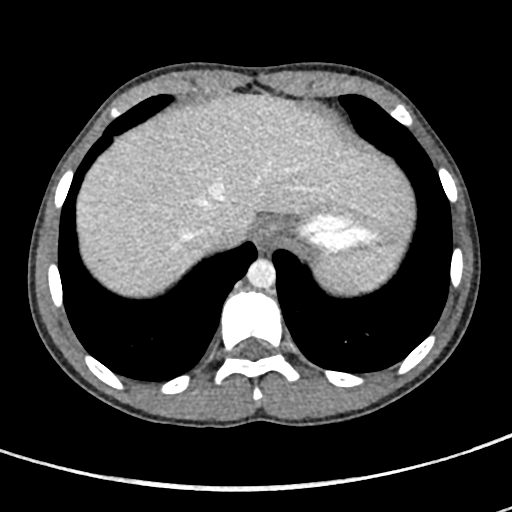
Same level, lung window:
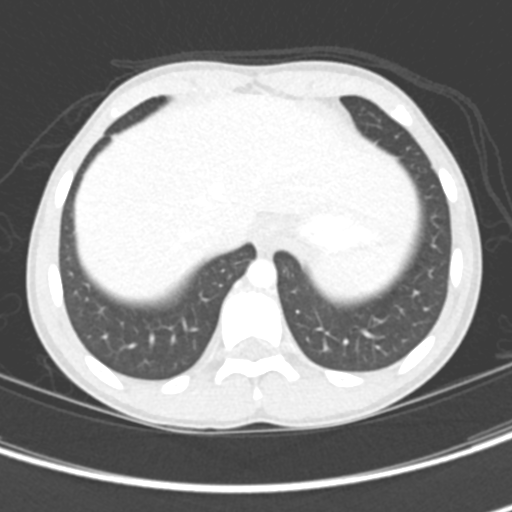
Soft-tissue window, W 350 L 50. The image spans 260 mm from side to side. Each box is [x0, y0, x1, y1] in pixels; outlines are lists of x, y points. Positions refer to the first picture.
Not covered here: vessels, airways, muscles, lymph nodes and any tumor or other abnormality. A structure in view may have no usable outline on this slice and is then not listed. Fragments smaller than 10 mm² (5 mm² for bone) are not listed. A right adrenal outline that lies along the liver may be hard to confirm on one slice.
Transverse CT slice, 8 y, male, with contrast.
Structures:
Vertebral canal: [243, 340, 262, 360]
Right lung: outline 154,96 169,99 143,120 114,133 93,158 79,182 73,202 73,233 81,267 89,279 110,296 134,304 152,304 174,294 199,266 215,256 249,242 255,249 255,258 223,298 215,330 201,356 188,369 168,379 139,379 105,365 76,334 64,304 58,250 62,209 82,161 115,120
Left lung: outline 343,96 370,100 415,139 439,179 447,199 451,226 447,294 437,320 406,355 386,367 371,371 329,369 304,354 282,312 276,286 278,273 273,259 279,250 288,252 327,299 348,304 375,296 387,288 404,269 414,250 420,228 416,186 397,157 381,149 356,128 341,103
Esophagus: [248, 212, 278, 242]
Liver: outline 228,94 263,96 301,106 326,121 347,145 389,163 403,176 411,190 413,222 409,234 403,239 391,239 360,218 334,209 314,208 300,213 262,209 246,225 244,239 206,252 162,291 145,296 126,296 110,289 88,267 78,235 77,200 90,171 108,146 132,128 165,112
Spleen: outline 400,241 405,242 406,245 396,269 385,282 366,293 351,296 335,295 318,282 311,268 312,261 319,257
Stomach: outline 312,210 336,211 357,218 389,241 332,253 314,251 286,234 280,226 278,217 278,214 297,215
Bone: [48, 265, 61, 305]; [55, 171, 72, 206]; outline 88,356 107,368 117,378 121,384 121,387 113,387 102,381 95,375 86,363 86,357; [162, 376, 188, 394]; outline 276,355 280,355 297,373 298,377 296,379 289,380 281,372 271,369 255,376 247,376 239,372 233,372 223,377 219,383 216,382 216,375 228,358 243,359 256,362 260,359; outline 252,291 263,294 275,303 279,311 281,327 279,343 275,346 269,341 251,334 227,349 222,334 224,307 232,296 240,292 247,293; [326, 371, 361, 386]; [391, 105, 411, 124]; outline 429,337 433,337 433,343 428,352 413,367 401,373 400,368 405,359 413,350; [439, 169, 456, 200]; [451, 249, 462, 285]
Body surface (skin): outline 185,62 242,66 330,62 359,68 382,78 404,94 439,138 459,170 471,203 479,241 480,274 473,313 461,339 443,364 417,387 369,415 331,425 290,427 254,422 231,427 185,427 142,421 108,405 71,379 51,356 32,318 27,284 32,232 49,181 68,148 111,94 140,74